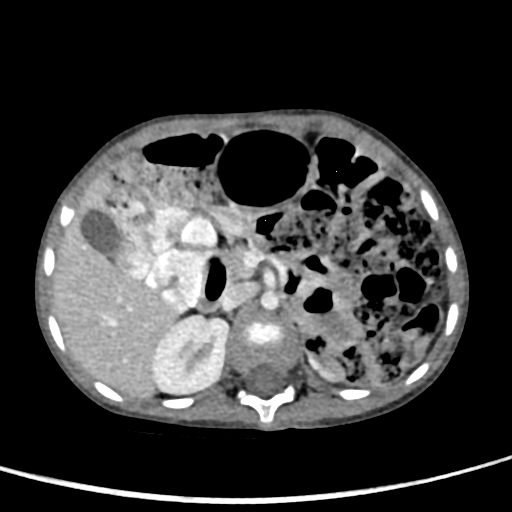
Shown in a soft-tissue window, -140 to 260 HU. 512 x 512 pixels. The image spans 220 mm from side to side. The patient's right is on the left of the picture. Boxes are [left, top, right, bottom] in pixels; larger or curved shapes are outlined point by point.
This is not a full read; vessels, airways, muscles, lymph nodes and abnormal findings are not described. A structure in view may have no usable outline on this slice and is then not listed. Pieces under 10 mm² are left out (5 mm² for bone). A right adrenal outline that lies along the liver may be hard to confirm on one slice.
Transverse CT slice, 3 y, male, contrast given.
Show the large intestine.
Outline 196,130 220,132 225,138 213,165 215,197 203,211 218,234 219,246 217,251 208,253 204,258 195,304 177,315 148,287 125,275 114,264 113,259 122,249 124,238 118,222 104,208 106,173 125,155 149,140 173,132; outline 323,133 349,138 392,167 422,205 437,237 445,281 445,292 440,301 443,320 413,368 399,380 386,385 352,386 329,363 342,347 364,337 351,315 354,304 352,289 335,265 313,251 289,256 269,255 256,245 252,237 252,223 256,216 289,204 306,190 314,172 313,142; [302, 333, 328, 355].
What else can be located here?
- Spinal canal: [249, 366, 279, 396]
- Liver: outline 100,174 104,175 102,204 83,212 77,223 79,236 122,275 146,288 175,318 157,341 151,358 150,375 157,392 149,398 126,395 81,365 68,349 56,316 54,273 62,239 84,194
- Gallbladder: [79, 209, 122, 256]
- Stomach: outline 256,126 278,128 304,139 311,152 312,169 305,186 295,197 276,207 252,211 235,207 222,198 215,166 233,134
- Pancreas: [226, 243, 253, 278]
- Duodenum: [197, 254, 228, 313]; [279, 263, 306, 304]
- Small intestine: [210, 205, 249, 236]; outline 310,253 327,260 349,287 352,293 349,316 361,331 360,338 341,345 328,358 327,364 319,359 331,344 331,339 326,333 319,330 298,333 283,321 285,311 302,298 308,285 305,271 289,260
- Right kidney: outline 193,315 202,315 206,319 220,318 228,325 221,373 216,381 193,393 171,394 161,391 152,376 157,347 173,325
- Left kidney: [309, 358, 338, 381]
- Bones: [44, 248, 54, 275]; [49, 316, 64, 349]; [60, 206, 74, 225]; [95, 382, 121, 401]; [163, 398, 192, 408]; outline 289,387 293,389 292,399 290,401 281,403 275,409 271,420 267,422 261,420 260,414 255,408 248,404 243,404 240,401 241,398 238,395 242,391 246,395 253,395 262,400 269,400 275,395 283,393; [248, 323, 279, 343]; [340, 389, 368, 399]; [406, 364, 428, 384]; [421, 190, 437, 219]; [446, 248, 456, 271]; [446, 304, 457, 334]
- Skin surface: outline 286,108 328,110 372,126 396,144 438,190 459,234 469,282 465,322 449,361 427,388 403,405 370,419 336,427 283,431 193,429 133,419 101,407 87,397 59,366 43,337 36,314 36,257 44,226 60,193 101,146 120,132 146,120 175,114